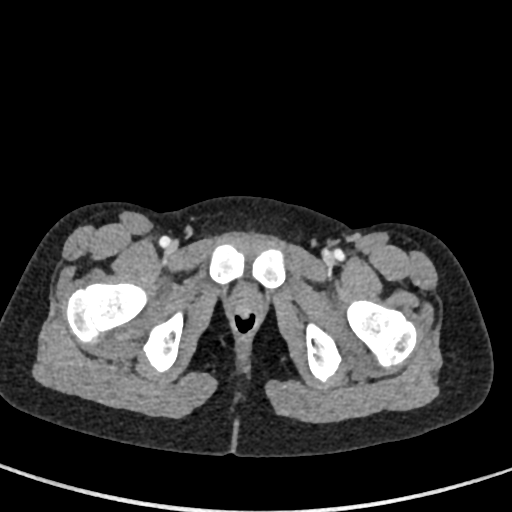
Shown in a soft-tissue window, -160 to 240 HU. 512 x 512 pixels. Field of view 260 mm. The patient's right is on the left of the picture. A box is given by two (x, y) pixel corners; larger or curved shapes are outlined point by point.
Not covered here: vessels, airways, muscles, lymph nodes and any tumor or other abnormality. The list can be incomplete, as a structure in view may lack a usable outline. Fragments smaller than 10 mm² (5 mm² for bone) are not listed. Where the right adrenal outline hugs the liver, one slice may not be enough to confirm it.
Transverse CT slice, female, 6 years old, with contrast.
Structures:
[{"structure": "rectum", "location": ["(231, 306)-(259, 338)"], "area": "1.9 cm²"},
{"structure": "right proximal femur", "location": ["outline (120, 283) (133, 284) (143, 290) (146, 299) (141, 310) (131, 319) (104, 329) (94, 340) (87, 341) (77, 336) (67, 316) (67, 305) (71, 295) (81, 288) (94, 284)"], "area": "8.5 cm²"},
{"structure": "left proximal femur", "location": ["outline (356, 300) (367, 300) (385, 308) (396, 310) (402, 313) (411, 323) (415, 331) (415, 342) (410, 352) (400, 362) (390, 366) (381, 364) (372, 349) (353, 331) (346, 317) (346, 310)"], "area": "7.8 cm²"},
{"structure": "other bones", "location": ["(144, 313)-(182, 371)", "(210, 245)-(243, 283)", "(252, 249)-(285, 288)", "(306, 324)-(340, 381)"]},
{"structure": "skin surface", "location": ["outline (224, 196) (279, 200) (353, 226) (407, 224) (438, 238) (456, 258) (469, 281) (491, 345) (492, 379) (479, 406) (449, 425) (409, 439) (329, 457) (253, 460) (172, 455) (107, 443) (41, 423) (1, 401) (1, 309) (37, 246) (62, 217) (80, 207) (100, 202) (127, 202) (156, 210) (172, 210)"]}]